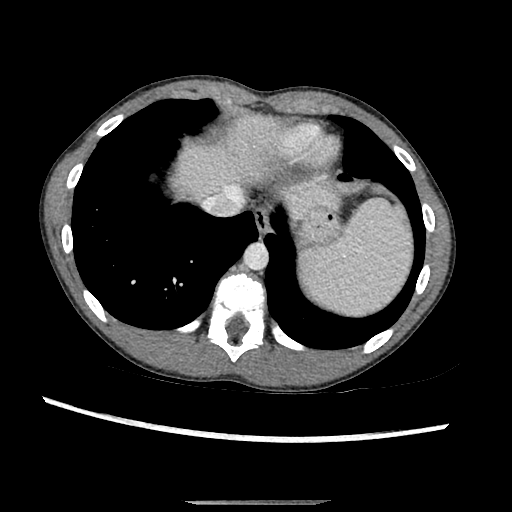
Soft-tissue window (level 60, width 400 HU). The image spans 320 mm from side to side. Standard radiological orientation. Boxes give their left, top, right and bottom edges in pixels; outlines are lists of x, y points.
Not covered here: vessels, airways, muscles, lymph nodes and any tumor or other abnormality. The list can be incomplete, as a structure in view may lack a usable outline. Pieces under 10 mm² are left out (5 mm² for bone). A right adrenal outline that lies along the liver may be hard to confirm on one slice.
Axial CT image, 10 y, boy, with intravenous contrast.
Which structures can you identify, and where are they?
[{"structure": "vertebral canal", "location": ["outline (232, 317) (241, 317) (247, 323) (247, 329) (241, 336) (232, 336) (226, 330) (226, 324) (228, 320)"]},
{"structure": "right lung", "location": ["outline (206, 99) (213, 103) (215, 114) (202, 125) (179, 133) (175, 138) (177, 144) (151, 168) (144, 182) (152, 186) (168, 206) (188, 204) (215, 218) (232, 218) (249, 212) (253, 216) (257, 237) (221, 274) (207, 306) (198, 315) (169, 329) (139, 327) (115, 317) (82, 279) (74, 256) (74, 191) (98, 143) (127, 118) (161, 100)"], "area": "area 97.2 cm²"},
{"structure": "left lung", "location": ["outline (336, 116) (350, 118) (366, 126) (405, 167) (419, 201) (425, 243) (423, 262) (413, 292) (401, 314) (387, 328) (356, 345) (323, 349) (293, 339) (284, 332) (268, 308) (266, 269) (270, 250) (264, 240) (269, 234) (279, 235) (272, 224) (272, 217) (279, 212) (283, 215) (285, 231) (293, 247) (293, 275) (300, 294) (318, 310) (340, 318) (359, 320) (387, 308) (406, 285) (416, 251) (412, 222) (402, 200) (376, 177) (355, 177) (345, 169) (346, 136) (343, 127) (333, 119)", "left=342, top=174, right=350, bottom=178"], "area": "area 40.5 cm²"},
{"structure": "heart", "location": ["outline (231, 106) (314, 117) (335, 123) (342, 136) (336, 165) (313, 180) (278, 193) (266, 194) (255, 190) (246, 181) (233, 154) (206, 133) (208, 125)"], "area": "area 31.9 cm²"},
{"structure": "esophagus", "location": ["outline (259, 206) (267, 206) (269, 209) (269, 222) (271, 227) (270, 231) (263, 236) (261, 236) (258, 232) (254, 217) (254, 210)"], "area": "area 1.6 cm²"},
{"structure": "liver", "location": ["outline (200, 142) (215, 144) (228, 152) (236, 161) (244, 184) (229, 183) (218, 192) (195, 202) (179, 200) (175, 197) (170, 186) (172, 170) (180, 152) (186, 146)", "outline (313, 182) (324, 183) (334, 188) (339, 193) (341, 199) (339, 207) (335, 209) (324, 204) (316, 205) (307, 210) (296, 221) (292, 221) (290, 218) (290, 213) (282, 200) (281, 195) (287, 191)"], "area": "area 17.9 cm²"},
{"structure": "spleen", "location": ["outline (375, 197) (387, 200) (392, 206) (397, 204) (403, 211) (412, 244) (409, 271) (397, 293) (382, 307) (364, 315) (341, 313) (322, 305) (307, 293) (300, 281) (299, 259) (308, 248) (336, 240) (356, 210) (366, 200)"], "area": "area 35.8 cm²"},
{"structure": "stomach", "location": ["outline (319, 206) (328, 207) (339, 215) (342, 224) (340, 234) (335, 239) (325, 244) (300, 248) (296, 247) (295, 233) (300, 220) (309, 211)"], "area": "area 5.9 cm²"},
{"structure": "bone", "location": ["outline (65, 225) (67, 225) (70, 228) (72, 238) (72, 246) (68, 252) (64, 250) (61, 240) (61, 232)", "left=67, top=164, right=82, bottom=188", "outline (85, 290) (89, 292) (102, 307) (106, 319) (105, 321) (101, 320) (86, 303) (83, 296)", "outline (117, 115) (122, 116) (120, 122) (107, 133) (103, 135) (98, 135) (97, 131) (100, 126) (110, 118)", "left=179, top=321, right=198, bottom=332", "outline (237, 274) (250, 278) (261, 285) (263, 300) (260, 308) (263, 331) (262, 342) (257, 344) (257, 347) (246, 350) (235, 361) (232, 361) (223, 348) (211, 341) (208, 337) (208, 331) (221, 282) (225, 278) with a hole (239, 310) (244, 314) (250, 326) (242, 338) (242, 344) (231, 346) (226, 341) (227, 334) (224, 324) (227, 318)", "outline (276, 327) (278, 327) (286, 336) (301, 345) (302, 348) (292, 349) (278, 342) (273, 332) (274, 328)", "outline (387, 330) (392, 331) (389, 338) (378, 348) (366, 353) (364, 351) (364, 346) (366, 343) (377, 334)", "outline (394, 146) (400, 147) (409, 154) (413, 160) (415, 169) (410, 170) (406, 167) (396, 155) (394, 151)", "outline (426, 265) (430, 271) (429, 278) (423, 291) (421, 293) (418, 293) (416, 290) (416, 283) (420, 272)", "outline (424, 204) (427, 204) (434, 214) (435, 223) (432, 231) (429, 231) (424, 223) (422, 211) (422, 206)"]},
{"structure": "body surface (skin)", "location": ["outline (197, 74) (227, 78) (259, 90) (313, 86) (352, 96) (376, 110) (398, 130) (438, 186) (449, 209) (455, 236) (454, 265) (447, 286) (416, 329) (390, 354) (357, 376) (333, 387) (308, 393) (270, 393) (235, 383) (163, 377) (138, 367) (112, 348) (89, 326) (66, 295) (46, 253) (39, 223) (42, 188) (52, 166) (91, 124) (134, 91) (161, 80)"]}]